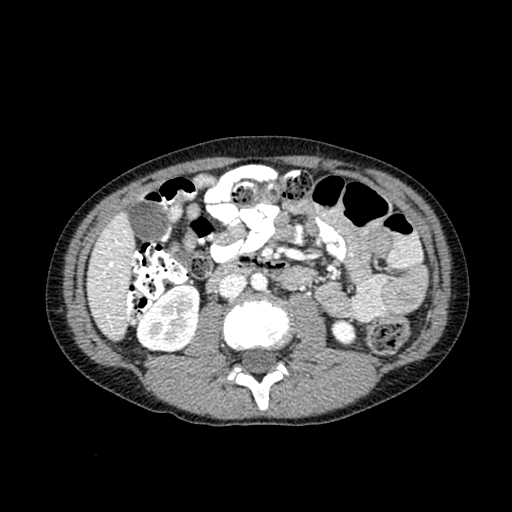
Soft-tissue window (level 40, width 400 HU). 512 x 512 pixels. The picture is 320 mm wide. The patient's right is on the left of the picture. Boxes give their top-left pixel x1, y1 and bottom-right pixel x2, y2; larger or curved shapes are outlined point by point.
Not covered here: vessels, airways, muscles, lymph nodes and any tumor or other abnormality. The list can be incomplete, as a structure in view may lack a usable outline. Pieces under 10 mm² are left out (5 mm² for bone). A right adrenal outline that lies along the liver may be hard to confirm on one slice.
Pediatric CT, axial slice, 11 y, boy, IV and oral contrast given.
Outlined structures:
Liver at outline [122, 210, 131, 228, 134, 249, 126, 293, 126, 326, 122, 335, 112, 340, 96, 322, 88, 300, 87, 284, 94, 246, 106, 225]. Gallbladder: outline [141, 202, 157, 203, 163, 207, 167, 214, 167, 230, 158, 239, 143, 239, 136, 235, 132, 230, 128, 213, 132, 207]. Duodenum at outline [243, 255, 254, 255, 273, 260, 284, 260, 287, 262, 288, 267, 287, 269, 282, 271, 230, 273, 220, 280, 218, 288, 214, 293, 208, 292, 205, 288, 206, 284, 216, 269, 221, 264, 229, 262, 232, 259]. Small bowel: outline [248, 164, 274, 167, 278, 174, 307, 168, 316, 178, 327, 174, 351, 176, 374, 187, 399, 206, 413, 223, 428, 269, 428, 288, 419, 307, 413, 313, 385, 313, 367, 322, 333, 317, 317, 301, 316, 290, 329, 281, 339, 283, 349, 296, 356, 289, 343, 263, 316, 246, 298, 247, 271, 240, 257, 251, 216, 263, 207, 244, 192, 249, 182, 243, 187, 226, 185, 216, 175, 221, 169, 236, 163, 240, 169, 228, 168, 211, 160, 202, 144, 199, 154, 187, 175, 176, 191, 176, 204, 170, 212, 176, 222, 177, 230, 170]; outline [296, 264, 308, 266, 316, 271, 316, 277, 312, 285, 306, 290, 284, 289, 279, 287, 271, 277, 275, 274, 279, 274, 289, 270]. Large bowel at outline [144, 242, 179, 242, 188, 250, 205, 250, 211, 258, 212, 270, 204, 279, 189, 275, 182, 283, 166, 281, 158, 296, 143, 312, 137, 323, 132, 325, 128, 322, 127, 297, 133, 255]; outline [297, 169, 307, 170, 313, 179, 311, 193, 299, 202, 281, 200, 272, 204, 257, 202, 251, 207, 239, 207, 231, 199, 232, 187, 238, 180, 250, 179, 259, 182, 268, 182]; outline [388, 315, 397, 315, 406, 318, 409, 323, 409, 332, 404, 344, 397, 352, 391, 355, 378, 355, 371, 352, 366, 346, 364, 341, 364, 332, 372, 321, 379, 317]. The right kidney is at outline [180, 285, 192, 286, 199, 295, 196, 324, 190, 339, 181, 348, 172, 351, 145, 346, 138, 337, 140, 321, 162, 295]. The left kidney is at outline [340, 319, 351, 324, 355, 333, 355, 340, 348, 345, 340, 343, 336, 339, 331, 330, 332, 324]. The bone is at outline [263, 300, 280, 308, 285, 313, 288, 323, 287, 330, 277, 341, 268, 346, 231, 346, 224, 337, 224, 321, 226, 316, 236, 306]; outline [280, 365, 285, 368, 286, 372, 280, 379, 275, 381, 270, 386, 267, 396, 267, 406, 264, 409, 261, 409, 259, 407, 252, 391, 247, 386, 240, 384, 229, 377, 234, 370, 238, 368, 242, 373, 252, 377, 259, 383, 268, 374, 275, 371]. The body surface (skin) is at outline [231, 136, 294, 136, 347, 148, 405, 172, 438, 202, 453, 225, 463, 250, 469, 278, 469, 301, 456, 341, 422, 380, 374, 407, 328, 423, 215, 426, 191, 423, 131, 403, 91, 381, 67, 358, 48, 322, 46, 280, 54, 248, 68, 221, 94, 193, 131, 168, 186, 146].